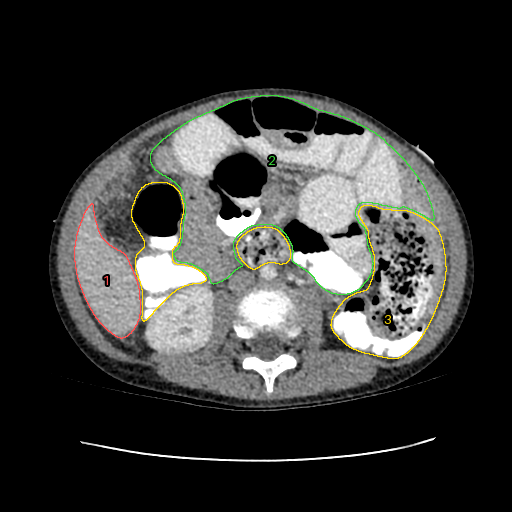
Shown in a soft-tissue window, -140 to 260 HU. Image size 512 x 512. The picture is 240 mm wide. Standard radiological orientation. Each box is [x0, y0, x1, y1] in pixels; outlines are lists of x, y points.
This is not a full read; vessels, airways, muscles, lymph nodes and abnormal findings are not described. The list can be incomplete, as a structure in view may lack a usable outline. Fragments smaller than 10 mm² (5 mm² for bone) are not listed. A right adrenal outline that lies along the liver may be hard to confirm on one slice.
Transverse CT slice, 3-year-old male, IV contrast given.
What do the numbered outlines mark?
1: liver
2: small intestine
3: large intestine
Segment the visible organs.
| Label | Position |
|---|---|
| Liver | outline 91,203 101,236 126,255 139,288 139,319 131,333 122,338 108,331 95,317 76,274 76,234 83,214 |
| Large intestine | outline 151,182 167,182 179,191 183,214 180,238 172,250 172,259 177,264 198,269 206,280 177,289 143,321 142,290 135,270 135,257 144,246 144,241 132,221 131,209 138,191; [236, 226, 290, 269]; outline 363,205 413,212 438,229 443,243 446,271 439,301 420,339 398,358 353,349 338,338 330,325 342,301 365,290 372,278 374,255 368,231 358,215 |
| Right kidney | outline 196,285 209,288 213,299 211,332 207,342 202,347 189,351 163,352 153,348 145,338 145,329 152,316 175,293 |
| Small intestine | outline 260,95 293,98 348,118 375,132 406,161 427,192 433,220 403,206 397,208 371,202 357,206 355,215 365,229 373,264 368,279 351,293 336,294 322,288 307,271 292,261 293,251 288,238 271,224 252,225 236,237 233,249 242,266 217,283 211,283 208,275 198,267 177,261 173,255 182,237 185,203 180,188 152,166 152,149 187,121 233,100 |
| Bones | outline 260,290 268,292 281,291 289,298 293,306 283,316 284,320 278,324 279,327 271,327 265,324 261,327 254,327 251,330 253,334 250,337 240,337 236,333 234,326 239,325 251,328 252,323 245,320 246,319 240,313 239,306 245,297; outline 282,354 292,356 295,359 296,364 294,367 282,371 274,378 272,390 270,392 267,390 265,380 259,372 254,369 246,369 242,365 242,362 247,357 256,357 263,361 273,361; [284, 325, 300, 337] |
| Skin surface | outline 288,93 324,96 367,114 423,151 445,178 465,216 473,251 471,295 456,333 428,366 394,387 368,397 311,407 240,410 142,389 110,376 75,343 58,313 52,294 50,243 58,213 73,184 87,166 118,139 168,110 216,95 272,96 |